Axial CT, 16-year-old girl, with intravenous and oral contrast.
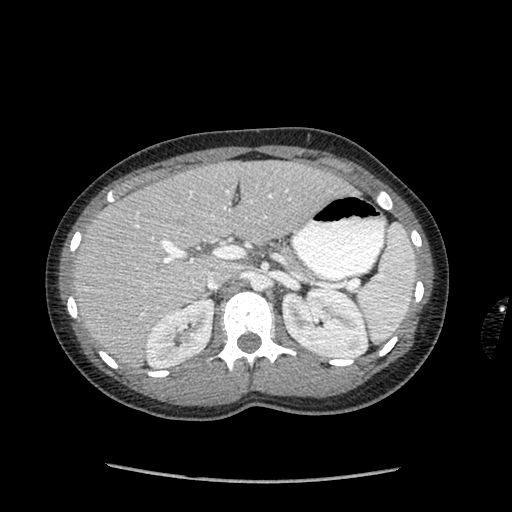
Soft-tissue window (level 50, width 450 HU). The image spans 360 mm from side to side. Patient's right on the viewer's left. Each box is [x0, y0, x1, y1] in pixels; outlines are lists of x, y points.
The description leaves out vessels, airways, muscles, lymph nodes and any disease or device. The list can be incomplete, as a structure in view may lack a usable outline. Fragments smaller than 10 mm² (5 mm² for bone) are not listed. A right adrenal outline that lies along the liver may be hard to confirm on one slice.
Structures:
| Organ or tissue | Where |
|---|---|
| Liver | outline 260,160 312,166 338,176 360,192 331,197 297,227 277,237 255,240 224,235 196,245 190,252 192,255 216,260 207,272 205,289 193,299 164,312 150,325 144,338 142,363 134,367 106,350 94,338 81,315 75,287 78,252 97,215 121,198 173,176 219,162; about 130.8 cm² on this slice |
| Right kidney | outline 204,299 210,299 214,304 211,333 204,347 192,357 171,367 159,369 150,367 146,361 145,350 148,334 153,326 166,314; about 16.6 cm² on this slice |
| Spinal canal | [238, 333, 260, 352] |
| Pancreas | outline 279,247 287,247 292,252 298,263 309,273 310,276 294,269 290,265 285,256 278,249; about 1.5 cm² on this slice |
| Left kidney | outline 324,289 347,296 358,308 368,344 362,354 347,358 318,355 303,347 289,333 282,317 284,296 293,292 303,298 310,291; about 23.0 cm² on this slice |
| Stomach | outline 341,196 357,196 376,206 385,217 385,239 376,263 368,272 329,281 314,275 300,262 290,239 325,204; about 30.0 cm² on this slice |
| Spleen | outline 393,221 398,221 403,226 413,249 414,285 403,319 385,341 375,344 370,339 356,293 378,272 389,227; about 21.2 cm² on this slice |
| Skeleton | [67, 297, 78, 317]; [69, 232, 81, 251]; [99, 351, 118, 368]; [107, 191, 114, 202]; [148, 370, 168, 378]; outline 240,292 259,295 271,305 270,311 273,315 270,330 271,340 279,346 294,351 296,353 294,356 281,353 273,362 265,356 255,356 249,362 246,357 242,356 234,361 231,369 227,366 219,356 228,339 222,319 225,313 223,305 with a hole 248,330 256,333 261,338 261,345 253,353 242,351 237,344 239,336; [329, 358, 353, 366]; [377, 192, 392, 209]; [379, 336, 397, 355]; [411, 230, 421, 246]; [414, 281, 424, 302] |
| Outer skin contour | outline 288,126 324,130 356,143 391,171 431,214 445,247 449,287 443,323 426,359 405,383 386,397 360,409 330,415 303,415 251,407 220,419 186,421 134,409 100,391 69,359 54,333 48,313 46,262 52,239 66,211 109,168 159,142 200,132; [482, 306, 503, 347] |